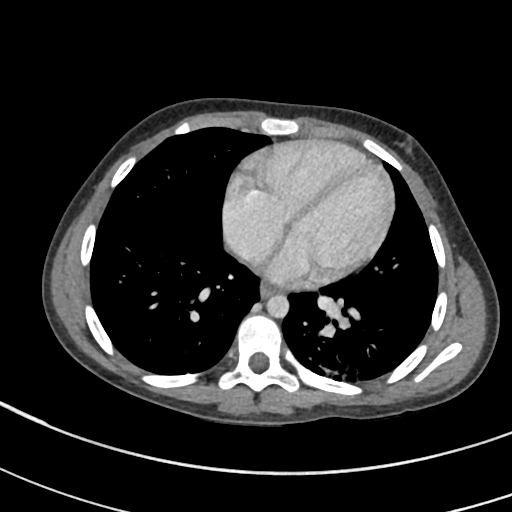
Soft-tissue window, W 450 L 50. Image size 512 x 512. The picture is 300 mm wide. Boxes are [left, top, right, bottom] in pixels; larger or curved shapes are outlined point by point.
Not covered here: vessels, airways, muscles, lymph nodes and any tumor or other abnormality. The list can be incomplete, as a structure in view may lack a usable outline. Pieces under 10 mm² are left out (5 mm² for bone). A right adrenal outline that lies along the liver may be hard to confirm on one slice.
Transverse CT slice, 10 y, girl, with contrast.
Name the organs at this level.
Right lung, heart, spinal canal, esophagus, left lung and left nipple region.
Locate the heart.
Outline 292,138 332,139 362,149 381,163 394,191 393,217 375,252 346,275 309,290 293,290 272,281 231,253 222,238 223,200 235,167 255,150.
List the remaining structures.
- Right lung: outline 204,128 228,128 268,139 244,155 231,170 221,202 221,248 258,278 259,298 239,320 227,350 212,365 200,371 156,373 131,361 106,332 92,301 90,261 100,221 116,187 167,138 with a hole 206,285 212,287 207,300 202,304 196,301 188,307 194,307 200,313 200,320 194,324 189,320 185,306 with a hole 159,299 160,304 155,310 147,308
- Spinal canal: [248, 352, 269, 373]
- Esophagus: outline 262,281 269,282 283,290 285,293 283,295 271,295 263,299 260,293 260,283
- Left lung: outline 388,165 407,185 423,218 435,257 437,290 429,324 413,349 380,375 363,379 354,367 352,378 348,363 344,367 335,367 321,361 315,366 318,369 315,371 301,363 286,342 282,323 290,311 289,296 303,292 316,295 315,304 328,320 315,334 323,344 326,342 323,339 333,338 339,330 345,332 362,321 356,307 347,305 342,296 333,297 323,290 354,278 373,260 383,244 396,211 396,190 386,168 with a hole 368,341 377,347 376,350 370,348 371,359 365,354
- Left nipple region: [393, 135, 414, 157]
- Bones: [80, 225, 95, 264]; outline 87,306 89,306 93,310 99,323 107,335 111,344 111,353 108,353 94,337 88,325 85,315; [111, 158, 134, 186]; [143, 374, 196, 387]; [176, 123, 189, 133]; outline 254,316 263,316 271,320 277,327 280,336 279,365 297,380 298,387 294,391 290,392 276,383 270,383 260,390 255,390 243,382 238,382 227,389 223,389 219,385 222,376 233,372 237,367 240,355 238,348 240,327 248,318 with a hole 256,351 262,351 269,358 270,366 261,374 255,374 247,364 248,358; [262, 119, 297, 134]; outline 288,351 293,358 307,370 319,376 355,386 359,388 360,391 358,393 350,395 340,394 326,391 306,383 300,377 297,368 286,358 286,353; outline 366,140 370,140 387,152 397,161 401,168 399,169 395,167 369,150 364,145 364,142; outline 423,345 426,347 426,350 420,361 403,377 393,382 389,382 388,380 395,369 415,350; outline 453,343 460,344 461,349 453,357 436,366 427,375 417,382 415,378 444,349; outline 430,226 433,226 436,229 442,242 445,256 445,262 443,266 439,264 434,252 430,238; [432, 293, 446, 329]
- Skin surface: outline 199,98 244,98 354,110 401,129 424,149 444,179 489,270 497,294 499,327 495,345 481,373 465,390 432,409 386,419 332,418 277,427 236,425 197,419 136,397 104,381 72,357 54,334 42,299 46,254 60,219 94,168 131,128 166,106